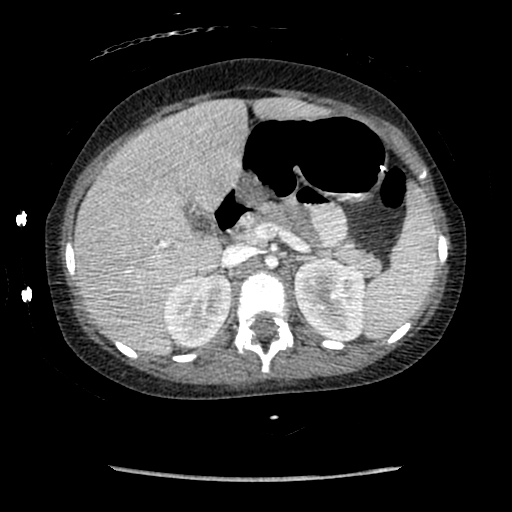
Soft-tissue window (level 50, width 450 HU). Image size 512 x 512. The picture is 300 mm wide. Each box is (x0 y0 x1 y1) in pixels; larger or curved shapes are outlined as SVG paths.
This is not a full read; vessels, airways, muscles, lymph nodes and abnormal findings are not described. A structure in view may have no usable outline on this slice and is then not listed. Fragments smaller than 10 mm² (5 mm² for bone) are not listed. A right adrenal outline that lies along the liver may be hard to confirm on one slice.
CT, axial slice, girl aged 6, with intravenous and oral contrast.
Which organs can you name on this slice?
Spinal canal, liver, gallbladder, spleen, stomach, pancreas, duodenum, large intestine, right kidney and left kidney.
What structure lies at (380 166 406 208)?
Large intestine.
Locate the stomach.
Outline M332 116H350L364 122L385 145L383 173L367 202L347 205L307 185L298 186L288 197L261 204H247L238 198L236 186L242 170L244 142L255 124L270 119L316 120Z.
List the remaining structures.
- Spinal canal: (255 318 275 337)
- Liver: outline M223 99L243 100L246 108V130L240 147L237 179L210 209L197 202L186 209V224L193 234L221 242L219 264L209 274H195L177 280L165 295L160 315L173 347L170 354L160 355L132 347L111 336L95 319L85 301L73 247L78 212L96 177L130 141L183 110Z; (252 98 331 117)
- Gallbladder: (188 205 213 235)
- Spleen: outline M409 180L425 192L431 209L436 237L433 279L421 303L404 323L383 335L367 337L362 330L365 289L390 264V251L406 220Z
- Pancreas: outline M264 204L281 205L289 215L294 228L292 230L273 222L261 223L255 227L254 231L264 241L262 244L249 245L236 241L232 237V231L236 225L253 209Z; outline M345 243H351L377 258L381 263V268L379 272L372 276H366L358 267L347 264L337 259L334 256V253L338 247Z
- Duodenum: outline M230 189L233 190L235 197L241 203L249 206L250 209L228 231L222 233L217 228L212 213L219 201Z
- Right kidney: outline M214 275L223 276L229 282L231 299L227 316L217 332L206 343L197 347L179 345L171 337L164 320L163 307L166 297L181 280L193 276Z
- Left kidney: outline M317 258L334 260L344 266L355 268L363 278L360 332L351 339L337 340L321 335L310 325L298 307L294 289L296 273L303 264Z
- Bones: (65 244 75 273); (116 342 136 357); (174 354 195 362); outline M258 273L272 276L281 283L283 286V308L278 313L264 310L255 313L251 317L248 326L253 332L251 343L258 345L262 352L266 354L272 342L279 339L278 330L285 324L292 336V344L285 349L278 350L273 355L269 361L267 371L262 370V360L256 352L244 347L240 352L235 343L240 323L238 308L242 285L250 276Z; (323 339 343 349); (388 323 409 342); (438 236 447 261)
- Skin surface: outline M238 58H269L318 66L376 89L408 118L439 168L465 225L463 284L455 311L442 336L403 371L374 383L343 389L227 399H172L141 393L112 381L86 364L66 342L48 287L44 234L49 211L79 152L104 117L140 88L176 72Z